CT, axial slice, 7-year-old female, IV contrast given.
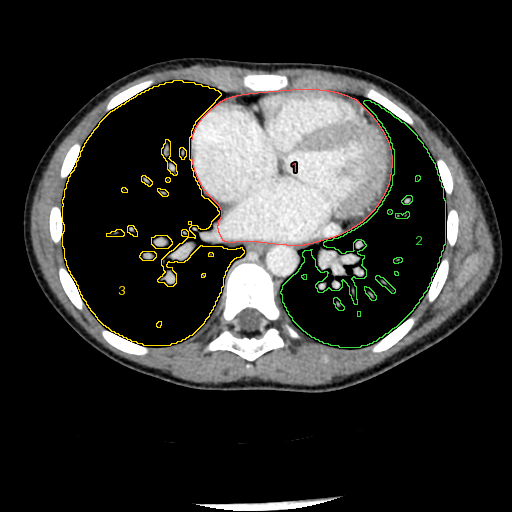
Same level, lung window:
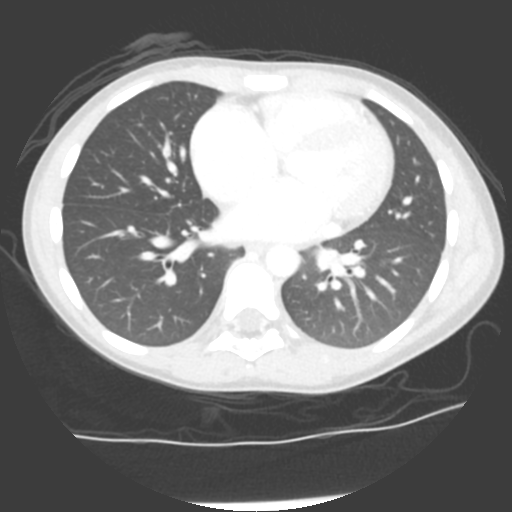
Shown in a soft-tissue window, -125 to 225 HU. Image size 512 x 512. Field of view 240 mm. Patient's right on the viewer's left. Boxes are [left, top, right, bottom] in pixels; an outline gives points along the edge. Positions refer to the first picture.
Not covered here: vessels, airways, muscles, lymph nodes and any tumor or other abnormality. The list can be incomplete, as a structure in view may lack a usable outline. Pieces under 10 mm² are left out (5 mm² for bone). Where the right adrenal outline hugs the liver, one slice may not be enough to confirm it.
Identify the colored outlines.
1: heart
2: left lung
3: right lung
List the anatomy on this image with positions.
Right lung: outline 173,80 194,82 221,93 195,122 189,138 193,175 201,194 217,207 219,214 206,229 196,225 189,228 195,238 188,237 161,260 165,272 157,280 172,286 176,282 176,274 166,266 167,262 183,262 200,245 228,249 242,247 244,253 230,263 213,309 192,335 170,345 143,345 103,325 82,298 64,258 62,199 80,151 99,122 137,94 with a hole 166,139 170,142 168,158 176,165 175,175 167,168 167,161 161,153 with a hole 156,235 166,235 172,243 167,248 156,248 151,243 151,238 with a hole 143,251 153,251 156,256 152,260 143,260 139,256
Heart: outline 291,89 338,92 356,99 373,116 391,149 392,167 387,189 375,209 362,222 334,237 304,245 224,241 217,228 221,210 201,186 192,164 194,129 211,108 226,98
Vertebral canal: [236, 307, 262, 332]
Esophagus: [247, 242, 269, 256]
Left lung: outline 364,100 378,104 404,122 417,135 435,163 445,200 445,244 427,290 396,327 367,345 339,347 323,343 303,331 288,314 280,291 304,261 302,252 312,249 317,268 328,272 315,285 317,290 322,292 328,287 338,290 343,279 349,286 353,302 357,303 356,287 351,278 366,275 361,265 364,256 357,253 366,245 357,239 353,243 353,251 341,253 333,247 324,246 323,242 342,236 365,222 382,203 392,184 394,150 388,134 363,103 with a hole 377,275 395,291 392,293 383,286 375,278
Bone: [49, 207, 61, 241]; [59, 269, 82, 308]; [61, 144, 79, 176]; outline 105,331 141,346 146,350 145,353 131,354 118,349 105,339 103,336 103,332; outline 143,82 150,83 146,87 124,101 109,109 108,108 108,104 115,96 128,88; outline 270,329 274,329 277,331 277,334 283,342 283,345 277,348 270,349 253,360 243,358 228,349 211,350 209,348 209,345 224,332 228,332 233,337 239,339 254,338 258,340 261,339; [224, 263, 278, 320]; [244, 75, 286, 90]; [289, 329, 296, 336]; outline 371,90 388,99 404,111 410,117 411,122 410,123 402,119 382,104 369,97 368,94; outline 410,319 413,321 411,327 399,340 387,349 381,351 374,351 373,349 385,337; [429, 260, 448, 300]; [438, 160, 452, 193]; [447, 210, 458, 244]
Body surface (skin): outline 184,58 345,66 379,76 423,104 449,130 472,162 497,219 501,264 492,289 478,309 449,335 409,359 354,385 323,392 185,387 122,365 81,337 50,303 30,265 23,229 30,182 58,133 95,96 140,69